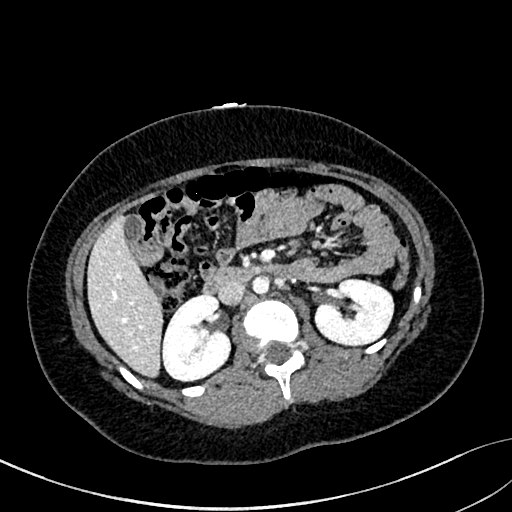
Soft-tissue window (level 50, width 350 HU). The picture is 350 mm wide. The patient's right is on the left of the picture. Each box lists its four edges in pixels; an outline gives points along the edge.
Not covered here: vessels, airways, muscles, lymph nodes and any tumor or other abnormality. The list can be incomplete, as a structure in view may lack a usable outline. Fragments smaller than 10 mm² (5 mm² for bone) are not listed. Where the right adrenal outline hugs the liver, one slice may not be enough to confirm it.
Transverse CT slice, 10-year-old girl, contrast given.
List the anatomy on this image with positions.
Liver at outline (120, 214) (123, 216) (121, 239) (162, 315) (160, 367) (157, 376) (152, 378) (134, 370) (111, 349) (96, 327) (89, 308) (87, 274) (92, 248). Gallbladder: left=122, top=214, right=143, bottom=246. The small bowel is at outline (178, 186) (182, 190) (182, 197) (180, 205) (172, 211) (171, 218) (174, 220) (185, 213) (192, 216) (184, 236) (187, 255) (166, 251) (158, 260) (148, 265) (140, 265) (136, 261) (132, 250) (140, 241) (145, 226) (145, 221) (138, 212) (138, 208) (146, 200) (160, 196) (169, 188); left=195, top=245, right=209, bottom=254; outline (326, 183) (343, 184) (359, 193) (367, 203) (379, 205) (391, 221) (396, 237) (392, 267) (380, 274) (353, 274) (328, 283) (270, 274) (272, 263) (286, 263) (304, 256) (340, 261) (364, 250) (362, 234) (353, 223) (336, 230) (330, 228) (332, 218) (342, 207) (327, 202) (302, 233) (248, 245) (206, 279) (201, 276) (198, 263) (202, 260) (213, 262) (217, 249) (233, 242) (230, 201) (270, 189) (296, 189) (303, 193) (315, 185); left=203, top=214, right=221, bottom=231. Large bowel: left=144, top=255, right=190, bottom=311; outline (248, 166) (263, 166) (276, 171) (289, 171) (310, 178) (313, 182) (304, 188) (294, 186) (276, 189) (264, 187) (257, 191) (244, 191) (235, 197) (226, 198) (214, 209) (195, 212) (186, 210) (184, 196) (185, 185) (188, 181) (203, 174) (223, 174); left=392, top=236, right=409, bottom=291. Right kidney at outline (202, 294) (214, 296) (219, 305) (202, 320) (199, 334) (205, 338) (214, 330) (223, 332) (231, 343) (229, 356) (223, 365) (208, 375) (192, 381) (180, 381) (173, 378) (164, 368) (162, 359) (164, 335) (177, 309) (189, 299). The duodenum is at outline (257, 264) (266, 264) (268, 268) (267, 270) (258, 273) (245, 282) (233, 278) (225, 279) (219, 284) (217, 291) (215, 293) (205, 292) (202, 289) (203, 285) (208, 282) (221, 268) (235, 266) (244, 269). Vertebral canal at left=264, top=342, right=292, bottom=364. Left kidney at outline (347, 279) (362, 279) (379, 285) (386, 289) (393, 298) (393, 314) (387, 328) (379, 338) (365, 345) (348, 346) (332, 341) (319, 331) (314, 320) (316, 309) (323, 303) (334, 305) (346, 318) (352, 318) (357, 313) (359, 305) (338, 288) (338, 285). Bone: left=120, top=368, right=141, bottom=388; left=182, top=386, right=204, bottom=396; left=244, top=300, right=297, bottom=346; outline (295, 351) (298, 351) (302, 355) (303, 362) (289, 375) (290, 395) (287, 399) (284, 397) (278, 380) (274, 376) (269, 375) (266, 372) (265, 367) (268, 364) (273, 364) (277, 366) (282, 365) (293, 355); left=366, top=339, right=385, bottom=353; left=414, top=287, right=420, bottom=301. Body surface (skin): outline (224, 104) (285, 106) (341, 120) (404, 158) (423, 173) (457, 210) (472, 239) (481, 269) (481, 326) (460, 374) (438, 399) (423, 410) (357, 439) (311, 447) (264, 463) (174, 463) (149, 459) (115, 444) (69, 407) (50, 385) (32, 342) (26, 290) (34, 252) (57, 203) (87, 164) (117, 140) (158, 120).